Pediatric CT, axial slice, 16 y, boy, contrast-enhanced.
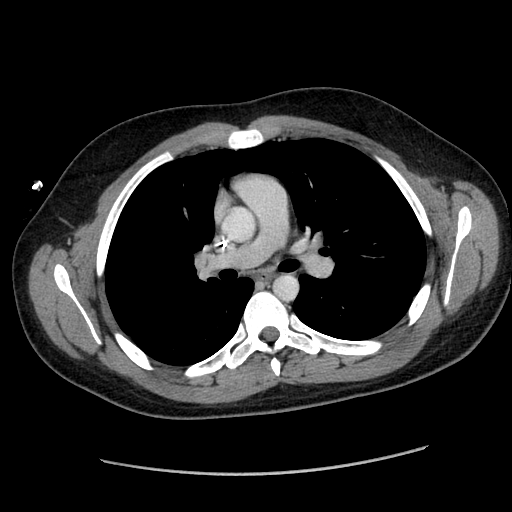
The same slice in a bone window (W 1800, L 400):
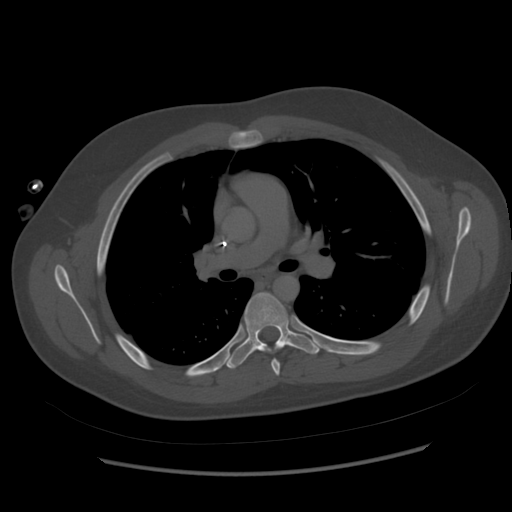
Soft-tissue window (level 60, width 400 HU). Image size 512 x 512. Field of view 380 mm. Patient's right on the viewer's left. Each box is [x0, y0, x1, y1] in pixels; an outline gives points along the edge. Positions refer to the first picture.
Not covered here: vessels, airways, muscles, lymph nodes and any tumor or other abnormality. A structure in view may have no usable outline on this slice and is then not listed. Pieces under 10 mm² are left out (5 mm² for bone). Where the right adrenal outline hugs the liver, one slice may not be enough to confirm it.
Anatomy:
- Spinal canal: outline 267,327 274,327 277,329 278,335 275,339 267,340 264,337 263,330
- Right lung: outline 211,150 231,150 232,154 228,170 217,180 213,200 213,236 192,254 195,275 206,282 209,278 219,280 223,270 233,270 237,279 248,278 253,289 235,332 226,342 200,361 174,365 149,355 119,325 106,294 106,260 120,215 139,184 169,162 with a hole 183,205 188,210 189,221 181,213
- Left lung: outline 308,138 344,144 374,162 397,187 423,234 425,268 419,288 399,319 372,337 335,337 307,325 296,314 294,301 300,293 299,278 305,274 319,280 332,276 336,262 330,255 321,253 330,244 324,241 321,229 313,231 308,223 299,220 290,192 280,178 249,169 230,173 240,150 269,142 with a hole 359,253 389,257 372,260 359,256
- Esophagus: [256, 272, 273, 282]
- Bones: outline 57,264 61,265 67,272 71,290 91,322 96,335 100,341 99,343 95,340 92,335 91,330 76,303 69,295 58,287 54,278 54,268; outline 167,152 171,156 171,158 149,171 134,187 121,208 109,240 103,268 99,273 96,268 97,249 102,230 115,201 128,182 141,168 155,158; outline 118,334 132,343 145,355 150,369 143,368 130,359 121,348 116,339 116,335; outline 259,292 268,292 274,296 283,306 289,320 293,315 307,327 326,336 348,341 372,341 379,344 379,347 364,355 338,354 322,347 314,354 289,345 277,348 275,342 280,335 279,330 275,326 266,325 257,336 269,351 256,349 234,368 223,364 213,372 198,376 187,375 186,372 191,366 209,358 225,346 235,335 240,324 245,335 231,346 229,353 231,355 244,341 248,336 244,321 245,310 251,298; outline 252,129 257,130 261,134 262,140 259,143 246,147 237,148 234,148 230,145 228,140 233,132 247,131; [270, 358, 280, 375]; outline 379,159 390,165 405,180 413,191 425,211 431,229 430,233 428,233 422,227 412,206 392,176 381,164; outline 424,286 429,287 429,295 426,304 419,317 413,323 410,323 409,309 415,297; outline 465,206 469,210 471,215 471,227 467,234 462,238 455,254 449,298 447,303 445,303 444,299 447,278 451,267 452,257 456,249 458,214 459,211
- Skin surface: outline 313,87 354,90 398,108 466,152 495,181 510,218 510,292 480,342 452,365 394,389 293,411 216,419 164,419 129,411 72,384 52,370 36,353 22,327 14,297 12,262 28,213 42,201 76,155 104,131 142,114 179,106 243,102 286,90